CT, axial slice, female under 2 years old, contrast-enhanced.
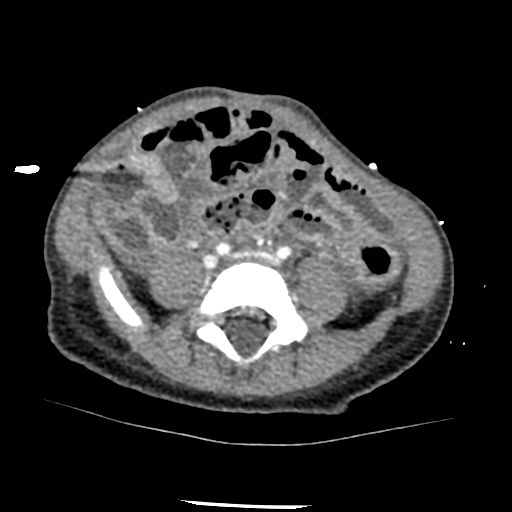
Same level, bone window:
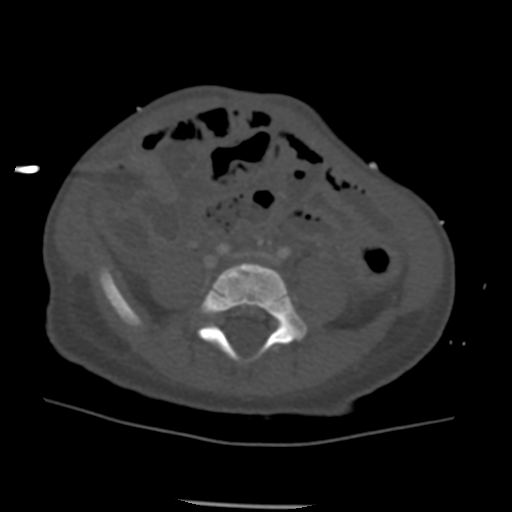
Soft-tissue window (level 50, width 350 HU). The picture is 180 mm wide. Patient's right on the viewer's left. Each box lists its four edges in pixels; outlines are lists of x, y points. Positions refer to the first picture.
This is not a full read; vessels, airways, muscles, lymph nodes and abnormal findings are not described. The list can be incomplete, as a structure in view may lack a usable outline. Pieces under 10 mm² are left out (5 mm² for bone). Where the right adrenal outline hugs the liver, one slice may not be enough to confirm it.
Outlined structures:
- Small intestine: outline (229, 103) (267, 108) (315, 139) (385, 207) (403, 232) (405, 244) (401, 246) (377, 235) (363, 237) (350, 249) (346, 268) (298, 247) (277, 224) (281, 196) (272, 178) (283, 162) (283, 144) (273, 131) (261, 127) (209, 146) (198, 169) (186, 173) (179, 182) (178, 196) (198, 205) (201, 234) (178, 243) (144, 272) (135, 272) (127, 267) (112, 251) (94, 218) (93, 193) (102, 168) (122, 145) (146, 128) (204, 106)
- Urinary bladder: left=179, top=173, right=214, bottom=200
- Large intestine: outline (259, 185) (272, 186) (279, 197) (277, 213) (269, 224) (255, 231) (219, 237) (214, 237) (206, 230) (199, 216) (200, 209) (205, 204) (226, 194); outline (258, 130) (273, 133) (280, 142) (282, 156) (277, 170) (267, 178) (242, 186) (216, 189) (214, 183) (202, 173) (202, 162) (207, 151) (220, 143); left=350, top=237, right=401, bottom=294
- Skeleton: outline (102, 270) (108, 271) (118, 290) (137, 315) (139, 319) (139, 322) (137, 324) (132, 325) (123, 320) (108, 300) (100, 283) (100, 273); left=199, top=324, right=237, bottom=358; outline (240, 264) (263, 266) (280, 276) (295, 311) (306, 327) (300, 339) (261, 352) (264, 343) (276, 327) (273, 316) (263, 308) (235, 305) (215, 313) (203, 310) (202, 304) (218, 277) (229, 268)
- Outer skin contour: outline (196, 87) (279, 95) (303, 103) (351, 149) (418, 196) (431, 209) (445, 232) (453, 263) (453, 294) (443, 329) (429, 350) (412, 366) (343, 411) (323, 416) (240, 414) (155, 399) (117, 385) (70, 360) (58, 350) (49, 335) (44, 236) (50, 210) (64, 181) (82, 156) (126, 118) (166, 95)